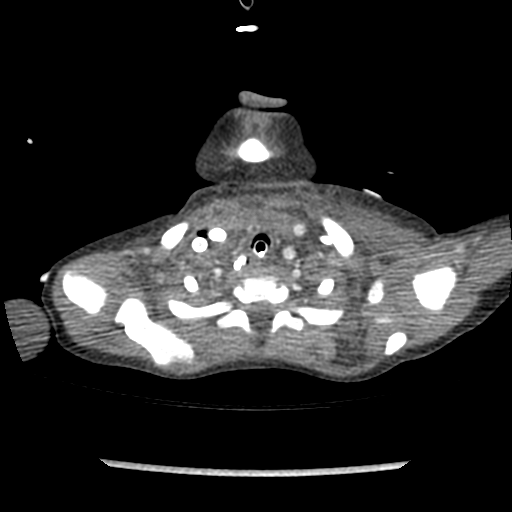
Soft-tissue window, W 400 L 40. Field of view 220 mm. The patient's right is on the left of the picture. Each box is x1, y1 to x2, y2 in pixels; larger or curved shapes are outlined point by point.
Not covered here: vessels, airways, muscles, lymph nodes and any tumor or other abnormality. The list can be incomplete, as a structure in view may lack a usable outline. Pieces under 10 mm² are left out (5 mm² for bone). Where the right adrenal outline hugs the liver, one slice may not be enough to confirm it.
Transverse CT slice, male, 2 years old, IV and oral contrast given.
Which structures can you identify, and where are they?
Esophagus: x1=233 y1=253 x2=250 y2=271. The spinal canal is at x1=248 y1=302 x2=273 y2=329. Bones at x1=63 y1=272 x2=105 y2=313; outline [129, 298, 134, 298, 143, 305, 147, 317, 153, 323, 169, 330, 177, 338, 189, 345, 192, 356, 185, 358, 174, 356, 167, 363, 157, 363, 145, 347, 127, 335, 124, 324, 115, 319, 122, 304]; x1=162 y1=223 x2=187 y2=248; x1=168 y1=300 x2=230 y2=318; x1=184 y1=276 x2=198 y2=292; x1=218 y1=309 x2=249 y2=331; x1=234 y1=278 x2=287 y2=303; x1=238 y1=139 x2=269 y2=161; x1=272 y1=310 x2=303 y2=331; x1=297 y1=308 x2=341 y2=324; x1=318 y1=279 x2=333 y2=294; outline [325, 218, 335, 222, 350, 237, 353, 246, 351, 252, 347, 256, 342, 255, 332, 243, 323, 224]; x1=368 y1=282 x2=382 y2=303; x1=385 y1=332 x2=406 y2=354; x1=413 y1=267 x2=455 y2=309. Skin surface at outline [243, 92, 285, 102, 285, 108, 299, 125, 311, 153, 316, 182, 372, 192, 445, 230, 490, 218, 510, 221, 510, 297, 478, 325, 436, 351, 355, 383, 328, 381, 274, 368, 170, 379, 93, 363, 52, 344, 34, 357, 24, 358, 10, 328, 8, 306, 18, 300, 36, 300, 48, 271, 71, 252, 109, 234, 166, 214, 204, 187, 207, 183, 196, 168, 200, 147, 216, 121].